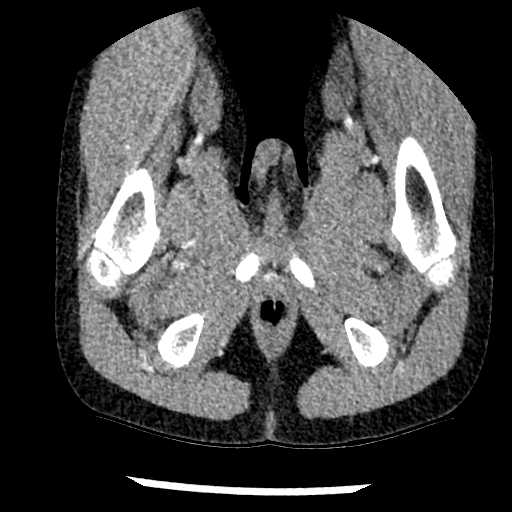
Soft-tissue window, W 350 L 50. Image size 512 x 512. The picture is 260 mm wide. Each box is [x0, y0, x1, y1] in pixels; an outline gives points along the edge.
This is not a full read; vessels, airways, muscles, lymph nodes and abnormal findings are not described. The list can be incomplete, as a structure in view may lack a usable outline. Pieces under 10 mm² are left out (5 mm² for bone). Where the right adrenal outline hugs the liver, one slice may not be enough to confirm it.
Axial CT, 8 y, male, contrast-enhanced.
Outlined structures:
[{"structure": "rectum", "location": ["[254, 297, 292, 344]"]},
{"structure": "prostate", "location": ["[261, 273, 284, 295]"]},
{"structure": "gonads (testes)", "location": ["[253, 139, 280, 171]", "[283, 148, 296, 180]"]},
{"structure": "right proximal femur", "location": ["outline 139,169 149,175 158,235 147,258 136,270 131,273 121,272 114,283 103,284 96,279 91,268 94,238 121,187"]},
{"structure": "left proximal femur", "location": ["outline 407,138 412,138 423,152 454,238 450,256 452,271 447,281 440,285 412,263 392,231 396,211 397,163 401,146"]},
{"structure": "other bones", "location": ["[158, 313, 203, 367]", "[235, 253, 258, 281]", "[290, 257, 313, 287]", "[344, 318, 388, 366]"]},
{"structure": "skin surface", "location": ["outline 186,11 200,13 210,24 235,85 247,131 254,141 278,140 293,146 300,143 312,70 328,27 341,18 379,32 415,56 450,90 470,117 487,149 492,169 494,251 491,320 484,360 475,383 465,398 443,417 396,436 330,448 302,449 277,445 215,447 178,441 122,424 88,407 72,389 60,361 54,318 56,198 63,129 72,88 80,72 111,45 148,24"]}]